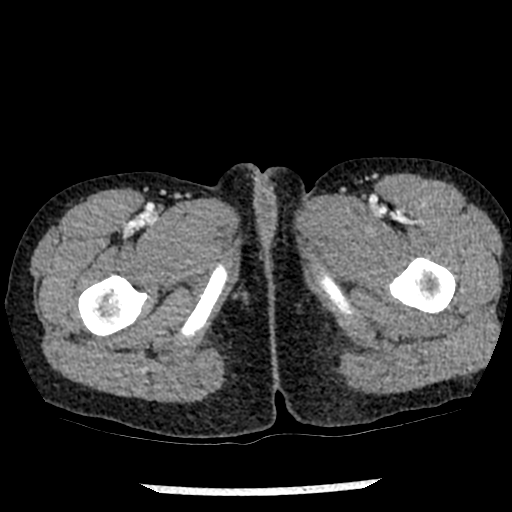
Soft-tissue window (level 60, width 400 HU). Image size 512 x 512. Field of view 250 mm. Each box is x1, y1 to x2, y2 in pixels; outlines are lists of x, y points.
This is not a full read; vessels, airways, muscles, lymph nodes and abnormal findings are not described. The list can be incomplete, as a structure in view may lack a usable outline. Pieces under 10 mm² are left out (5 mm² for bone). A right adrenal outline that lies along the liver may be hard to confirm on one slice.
Pediatric CT, axial slice, female aged 8, with intravenous contrast.
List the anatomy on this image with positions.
| Structure | Location |
|---|---|
| Right proximal femur | outline [114, 275, 126, 279, 138, 292, 147, 293, 147, 298, 133, 324, 112, 334, 97, 336, 90, 332, 82, 321, 78, 310, 78, 298, 88, 287] |
| Left proximal femur | outline [417, 256, 426, 257, 447, 268, 455, 278, 455, 292, 446, 307, 439, 312, 423, 311, 411, 307, 390, 293, 389, 287, 391, 283] |
| Other bones | outline [219, 265, 223, 267, 226, 273, 226, 278, 221, 291, 205, 323, 192, 335, 187, 336, 182, 332, 182, 328, 198, 303, 200, 296, 203, 293, 211, 275]; x1=322 y1=276 x2=350 y2=313 |
| Outer skin contour | outline [378, 157, 423, 158, 459, 168, 479, 181, 510, 217, 510, 301, 489, 359, 465, 395, 437, 407, 359, 426, 320, 428, 282, 416, 266, 429, 249, 435, 187, 439, 147, 433, 76, 415, 51, 403, 39, 390, 14, 338, 6, 311, 5, 293, 18, 244, 32, 218, 54, 195, 84, 180, 125, 172, 159, 172, 208, 182, 234, 166, 249, 164, 287, 168, 305, 178, 315, 178, 342, 162] |